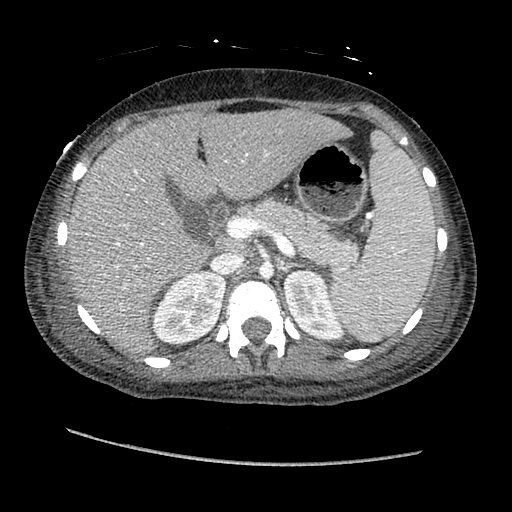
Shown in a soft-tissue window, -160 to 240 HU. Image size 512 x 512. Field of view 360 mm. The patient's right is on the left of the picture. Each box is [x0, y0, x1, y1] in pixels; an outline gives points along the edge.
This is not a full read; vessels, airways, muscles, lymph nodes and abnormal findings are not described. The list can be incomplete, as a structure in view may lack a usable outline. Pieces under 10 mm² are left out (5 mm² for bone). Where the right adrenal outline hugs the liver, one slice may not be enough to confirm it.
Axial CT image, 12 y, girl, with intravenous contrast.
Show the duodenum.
At [210, 201, 232, 228].
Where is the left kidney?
Outline 297,270 312,270 320,275 325,285 330,306 343,332 341,337 333,340 313,337 308,335 295,319 284,294 283,282 290,273.
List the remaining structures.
- Spinal canal: [242, 317, 271, 341]
- Liver: outline 281,109 303,110 331,118 349,128 350,134 316,145 278,183 249,199 235,199 221,191 203,197 184,188 172,176 165,176 161,180 164,195 183,231 206,247 206,260 201,267 174,278 153,302 149,322 156,348 143,355 119,348 86,308 70,267 72,208 93,163 124,133 155,118 181,112 243,114
- Gallbladder: outline 170,181 172,182 177,193 181,198 193,198 198,201 204,208 207,214 209,225 209,231 205,237 194,238 186,232 181,219 181,215 174,205 166,187 168,182
- Spleen: outline 375,129 398,144 419,171 433,209 435,248 427,285 411,314 392,334 369,343 352,337 343,328 329,288 335,279 362,259 370,233 375,210 370,186 370,166 374,156 371,132
- Stomach: outline 331,143 341,145 348,150 361,165 365,177 365,193 361,203 349,217 337,221 324,219 311,211 303,203 297,190 298,171 302,161 313,151
- Pancreas: outline 266,199 292,206 307,213 336,238 355,240 358,246 355,263 336,274 327,265 305,256 282,231 252,215 251,208
- Right kidney: outline 202,270 217,273 226,282 214,326 203,336 184,343 171,343 160,339 153,326 154,311 159,300 178,279
- Bones: [57, 222, 68, 244]; [72, 163, 86, 180]; outline 80,305 87,311 96,324 99,329 98,333 89,328 80,317 78,312 78,306; [145, 357, 169, 368]; outline 249,281 261,282 275,293 282,320 285,321 288,318 299,335 296,339 293,338 284,327 282,329 285,342 283,354 279,357 277,348 265,341 271,330 271,323 260,315 252,315 241,324 242,333 249,341 239,348 237,356 234,357 230,354 228,344 230,334 228,332 225,339 221,341 216,339 219,327 225,324 229,317 227,311 231,294 239,285; [344, 349, 369, 360]; outline 418,309 422,311 420,318 408,332 404,333 403,328 407,321; [423, 168, 435, 186]; [437, 229, 447, 250]
- Skin surface: outline 214,68 282,68 324,74 359,84 400,108 435,145 451,172 465,208 475,252 477,283 471,313 461,335 430,370 377,395 331,405 226,403 163,396 146,399 127,395 82,375 60,359 45,342 26,300 24,256 36,207 61,153 92,122 133,93 166,78